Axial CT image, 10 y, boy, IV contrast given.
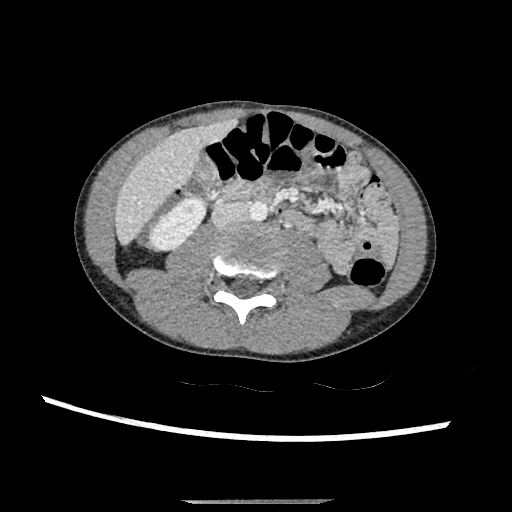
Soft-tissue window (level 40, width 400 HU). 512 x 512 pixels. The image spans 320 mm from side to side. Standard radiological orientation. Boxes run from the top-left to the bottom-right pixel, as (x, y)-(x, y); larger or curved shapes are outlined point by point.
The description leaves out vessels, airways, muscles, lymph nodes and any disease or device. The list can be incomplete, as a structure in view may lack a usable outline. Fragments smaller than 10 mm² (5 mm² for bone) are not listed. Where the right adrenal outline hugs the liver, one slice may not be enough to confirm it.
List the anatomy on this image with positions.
| Label | Position |
|---|---|
| Liver | outline (231, 119) (236, 119) (236, 122) (220, 138) (204, 144) (197, 151) (186, 180) (170, 192) (143, 227) (122, 245) (115, 228) (116, 201) (125, 178) (137, 162) (154, 145) (180, 130); about 21.8 cm² on this slice |
| Gallbladder | (194, 152)-(216, 180); about 1.8 cm² on this slice |
| Duodenum | outline (264, 177) (268, 178) (271, 181) (271, 199) (273, 205) (276, 208) (282, 208) (283, 212) (281, 215) (276, 216) (269, 205) (261, 199) (250, 198) (225, 200) (222, 198) (222, 187) (228, 182) (233, 180) (255, 182); about 4.4 cm² on this slice |
| Small intestine | outline (338, 142) (366, 159) (391, 199) (399, 223) (399, 238) (396, 258) (389, 270) (378, 245) (363, 238) (358, 242) (346, 272) (338, 274) (308, 236) (282, 220) (286, 206) (290, 205) (308, 217) (331, 218) (343, 229) (357, 222) (358, 211) (354, 207) (311, 187) (276, 187) (264, 174) (271, 153) (283, 143) (299, 153) (329, 154); about 36.5 cm² on this slice |
| Large intestine | outline (270, 109) (283, 112) (301, 124) (334, 138) (334, 148) (328, 153) (306, 153) (297, 151) (285, 141) (270, 153) (261, 177) (226, 181) (213, 201) (199, 195) (186, 195) (153, 222) (146, 235) (148, 247) (134, 240) (169, 195) (193, 173) (204, 182) (217, 178) (216, 166) (203, 150) (204, 146) (220, 140) (252, 112); (347, 239)-(386, 287); about 30.0 cm² on this slice |
| Right kidney | (148, 196)-(206, 251); about 7.8 cm² on this slice |
| Skeleton | outline (220, 290) (230, 293) (240, 299) (249, 299) (265, 293) (271, 295) (275, 299) (275, 303) (272, 306) (259, 305) (252, 308) (247, 313) (244, 322) (241, 323) (236, 311) (230, 305) (223, 302) (217, 302) (213, 298) (214, 295); outline (218, 256) (226, 265) (237, 265) (240, 269) (248, 269) (259, 272) (260, 271) (265, 274) (274, 271) (275, 273) (274, 275) (269, 277) (260, 277) (253, 273) (243, 272) (239, 272) (233, 275) (226, 275) (220, 273) (214, 266) (214, 259) |
| Outer skin contour | outline (226, 100) (248, 101) (269, 108) (312, 108) (337, 116) (379, 141) (412, 175) (431, 212) (435, 259) (423, 292) (398, 321) (354, 347) (306, 361) (206, 355) (181, 350) (148, 336) (119, 315) (95, 289) (80, 261) (74, 235) (78, 198) (90, 172) (111, 147) (143, 124) (178, 110) |